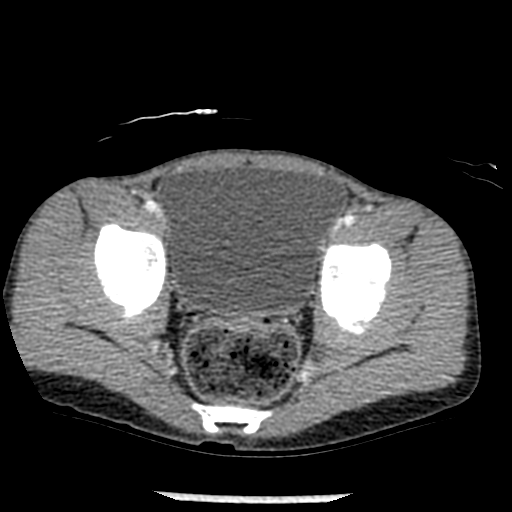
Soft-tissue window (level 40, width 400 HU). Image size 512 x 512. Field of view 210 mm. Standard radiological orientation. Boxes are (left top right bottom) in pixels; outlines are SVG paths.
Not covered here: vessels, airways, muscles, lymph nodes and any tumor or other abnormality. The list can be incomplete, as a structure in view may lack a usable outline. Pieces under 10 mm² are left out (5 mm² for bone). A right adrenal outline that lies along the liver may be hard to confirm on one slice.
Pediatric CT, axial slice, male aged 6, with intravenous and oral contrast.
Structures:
[{"structure": "large bowel", "location": ["(245 317 279 322)"]},
{"structure": "bladder", "location": ["outline M220 164L304 170L333 178L344 187L347 195L345 207L323 236L311 292L298 311L291 314L218 315L195 309L179 296L172 274L169 225L157 202L158 185L161 178L170 172Z"]},
{"structure": "rectum", "location": ["outline M210 320L289 327L299 340L301 354L287 392L273 403L259 405L207 402L198 397L184 374L181 349L188 332Z"]},
{"structure": "bone", "location": ["outline M110 224H116L128 231L151 234L160 241L163 249L165 272L161 289L151 304L130 317L124 316V307L112 301L104 292L94 262L100 231L102 227Z", "outline M194 404L212 407H239L259 412H270V414L265 417L259 423L257 429L251 433H247L244 431V428L248 425L246 422L237 421H215L214 425L218 429L217 431L210 432L203 426L202 416L192 406Z", "outline M374 243L387 252L390 274L384 284L385 293L379 309L368 321L360 320L358 323L363 331L355 333L342 328L323 308V262L331 246H369Z"]},
{"structure": "body surface (skin)", "location": ["outline M218 148L282 150L321 160L372 186L422 204L451 227L471 263L480 332L479 374L464 399L424 419L334 445L297 451L249 452L157 437L62 407L40 391L21 357L1 306V301H4L1 279L28 219L48 197L77 180L135 172L178 156Z"]}]